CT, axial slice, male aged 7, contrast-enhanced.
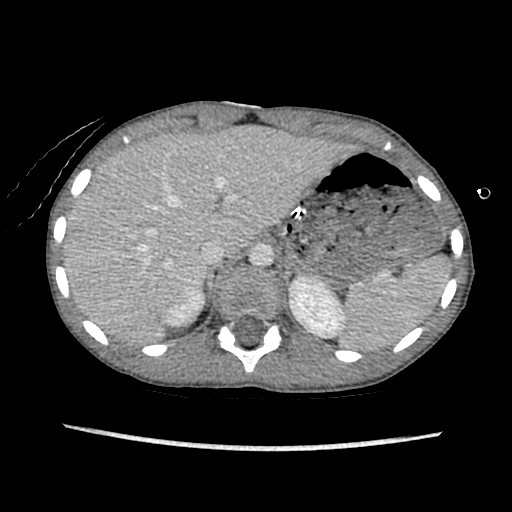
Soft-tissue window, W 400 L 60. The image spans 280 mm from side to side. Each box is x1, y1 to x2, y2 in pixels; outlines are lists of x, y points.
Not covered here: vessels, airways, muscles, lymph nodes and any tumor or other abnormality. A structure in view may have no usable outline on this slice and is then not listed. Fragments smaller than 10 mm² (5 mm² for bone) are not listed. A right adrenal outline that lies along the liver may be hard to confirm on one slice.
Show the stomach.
Outline [361, 150, 382, 156, 413, 180, 441, 217, 445, 229, 443, 243, 421, 259, 347, 285, 333, 285, 309, 275, 281, 272, 275, 257, 276, 236, 288, 211, 329, 168]; area 47.4 cm².
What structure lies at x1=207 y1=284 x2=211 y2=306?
Right adrenal.
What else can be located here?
- Vertebral canal: x1=235 y1=319 x2=263 y2=345
- Liver: outline [244, 125, 268, 126, 359, 147, 324, 168, 270, 227, 225, 257, 197, 286, 172, 299, 163, 310, 166, 330, 163, 337, 156, 341, 136, 342, 112, 335, 81, 308, 66, 273, 64, 240, 68, 216, 76, 198, 107, 158, 136, 141, 161, 134]; area 105.2 cm²
- Spleen: outline [435, 255, 446, 256, 451, 268, 437, 303, 423, 321, 383, 347, 351, 349, 339, 344, 338, 339, 347, 324, 345, 301, 352, 289, 372, 288, 393, 282, 424, 259]; area 18.2 cm²
- Right kidney: x1=164 y1=290 x2=205 y2=328; area 3.3 cm²
- Left kidney: outline [296, 276, 305, 276, 323, 282, 339, 300, 345, 314, 345, 326, 336, 337, 325, 338, 316, 335, 305, 329, 293, 316, 289, 306, 288, 289]; area 7.9 cm²
- Bone: x1=54 y1=217 x2=66 y2=242; x1=55 y1=267 x2=68 y2=296; x1=71 y1=169 x2=90 y2=195; x1=83 y1=321 x2=107 y2=344; x1=143 y1=344 x2=166 y2=356; outline [273, 326, 275, 326, 278, 330, 280, 337, 279, 344, 275, 349, 262, 355, 254, 365, 253, 370, 250, 372, 246, 371, 242, 361, 236, 355, 221, 346, 218, 337, 221, 329, 225, 327, 233, 335, 233, 345, 235, 347, 238, 347, 243, 351, 253, 351, 260, 348, 264, 344, 263, 337]; x1=336 y1=350 x2=360 y2=362; x1=394 y1=328 x2=422 y2=351; x1=418 y1=176 x2=440 y2=200; x1=441 y1=279 x2=456 y2=307; x1=451 y1=229 x2=463 y2=256
- Body surface (skin): outline [200, 100, 260, 106, 305, 106, 365, 116, 397, 132, 428, 161, 463, 214, 474, 266, 465, 305, 450, 328, 428, 351, 393, 377, 376, 385, 340, 392, 286, 394, 258, 389, 151, 385, 115, 371, 78, 342, 56, 309, 46, 272, 47, 223, 56, 192, 82, 155, 115, 127, 153, 110]